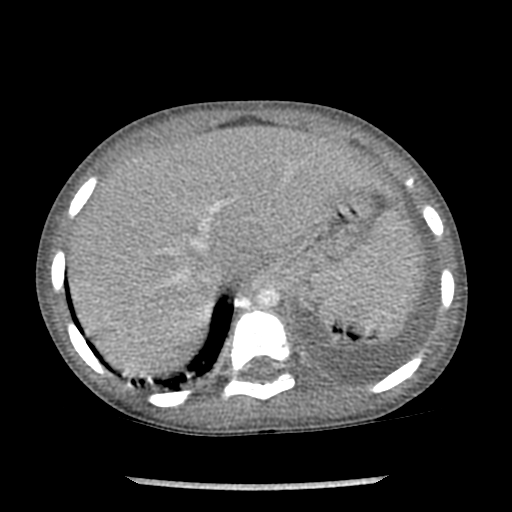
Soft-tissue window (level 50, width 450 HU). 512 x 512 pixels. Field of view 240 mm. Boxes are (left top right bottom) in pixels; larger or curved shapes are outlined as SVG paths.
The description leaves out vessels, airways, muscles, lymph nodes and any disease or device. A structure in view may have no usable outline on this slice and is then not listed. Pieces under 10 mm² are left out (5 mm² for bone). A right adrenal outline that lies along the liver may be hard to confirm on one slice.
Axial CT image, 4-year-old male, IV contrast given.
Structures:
Spinal canal: (246 355 275 381)
Right lung: outline M221 302L231 309L229 325L217 354L214 357H212L208 352H206L200 358L199 364L202 367L201 369L196 365V361L197 358L202 354V351L210 336L214 310L216 306Z
Liver: outline M264 126L308 132L357 150L381 169L390 192L372 183L350 185L306 232L261 255L228 266L217 285L201 337L175 364L147 372L128 371L112 365L98 351L84 328L70 276L72 236L91 196L110 175L144 152L186 143L213 132Z
Spleen: outline M392 209L402 215L411 233L414 250L411 284L400 313L389 326L362 329L332 313L317 296L314 285L322 270L347 255L380 216Z
Stomach: outline M366 186L371 187L379 199L375 216L351 247L316 271L302 294L289 293L275 283L248 284L251 274L278 251L316 231L327 220L344 193Z
Skeleton: (51 252 64 290); outline M69 324H72L82 336L85 343L101 366L103 373L96 371L88 365L76 351L70 339L68 331Z; outline M90 178H94L96 181L94 188L78 212L71 216L69 213L71 201L78 190Z; (150 391 189 406); outline M283 374H288L293 379L294 384L290 388L283 390L268 398L262 399L246 394H233L227 397L224 395V390L226 386L234 378L238 381L259 383L263 385L266 383L273 382Z; (230 310 289 372); outline M418 357L420 359V362L409 377L389 389L380 392H375L372 390V388L376 384L391 373Z; (406 178 412 186); (423 206 443 235); (441 270 454 307)
Outer skin contour: outline M224 100L300 101L357 116L398 143L421 166L445 201L457 229L465 263L467 305L463 329L453 355L438 377L395 411L369 423L319 431L234 436L177 433L139 423L104 402L73 372L55 345L38 302L36 260L46 218L68 178L92 150L127 124L175 106Z